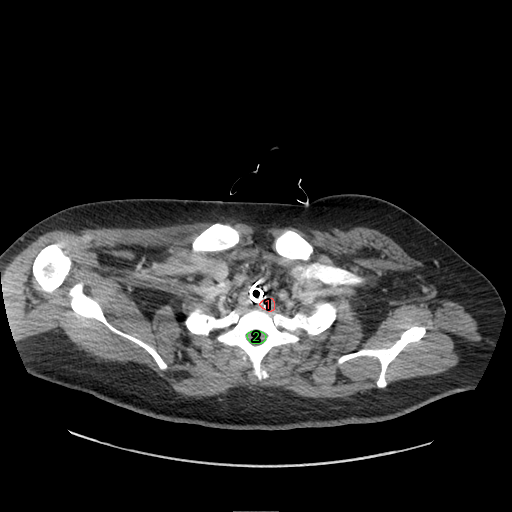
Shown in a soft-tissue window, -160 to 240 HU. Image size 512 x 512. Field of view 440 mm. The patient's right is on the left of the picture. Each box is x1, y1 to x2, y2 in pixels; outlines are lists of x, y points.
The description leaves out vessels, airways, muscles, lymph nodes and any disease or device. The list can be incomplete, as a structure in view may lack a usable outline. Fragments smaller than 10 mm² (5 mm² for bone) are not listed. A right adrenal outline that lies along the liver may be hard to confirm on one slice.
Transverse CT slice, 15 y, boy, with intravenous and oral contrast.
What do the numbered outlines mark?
1: esophagus
2: spinal canal
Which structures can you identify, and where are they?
| Organ or tissue | Where |
|---|---|
| Spinal canal | outline [253, 330, 259, 330, 263, 332, 266, 336, 265, 340, 261, 343, 250, 342, 246, 335, 248, 332] |
| Esophagus | outline [267, 298, 272, 298, 274, 301, 274, 309, 271, 311, 268, 311, 259, 305, 259, 303, 262, 300] |
| Skeleton | outline [49, 245, 58, 245, 62, 253, 70, 261, 70, 268, 63, 281, 50, 292, 43, 289, 38, 283, 32, 269, 33, 263, 38, 254]; outline [77, 284, 81, 284, 81, 292, 86, 297, 88, 297, 98, 304, 105, 320, 113, 328, 123, 334, 134, 337, 149, 346, 155, 351, 166, 366, 164, 368, 161, 368, 153, 356, 145, 348, 127, 337, 115, 332, 98, 319, 92, 317, 85, 317, 77, 314, 71, 306, 72, 296, 70, 295, 71, 289]; outline [322, 304, 329, 304, 335, 310, 335, 317, 327, 328, 317, 334, 311, 334, 303, 327, 292, 330, 280, 324, 275, 327, 280, 332, 295, 336, 297, 340, 272, 346, 267, 351, 259, 363, 260, 371, 266, 373, 265, 377, 263, 375, 259, 377, 256, 374, 253, 362, 243, 349, 238, 345, 230, 345, 218, 339, 232, 330, 238, 324, 236, 321, 227, 326, 213, 327, 207, 334, 193, 333, 186, 324, 190, 315, 197, 310, 200, 314, 216, 320, 231, 312, 236, 313, 239, 320, 245, 314, 255, 310, 267, 314, 272, 319, 276, 314, 292, 319, 297, 314, 308, 318, 316, 312, 317, 306] with a hole [251, 329, 260, 329, 268, 335, 261, 345, 253, 346, 247, 341, 245, 334]; outline [214, 224, 228, 226, 235, 230, 238, 235, 237, 242, 232, 246, 219, 250, 195, 250, 193, 247, 195, 239]; outline [288, 231, 295, 232, 311, 246, 312, 250, 307, 259, 287, 258, 277, 251, 276, 242, 278, 238]; outline [415, 326, 424, 328, 425, 333, 417, 341, 406, 344, 387, 365, 384, 373, 385, 385, 383, 386, 379, 386, 377, 384, 382, 366, 380, 360, 376, 356, 359, 355, 342, 362, 339, 361, 343, 356, 354, 354, 362, 350, 388, 349, 401, 338, 402, 334, 405, 331] |
| Outer skin contour | outline [338, 194, 372, 196, 401, 208, 451, 247, 495, 288, 503, 304, 503, 318, 485, 368, 471, 389, 376, 423, 273, 430, 222, 429, 137, 413, 89, 393, 41, 379, 26, 367, 12, 334, 2, 297, 0, 254, 45, 218, 72, 206, 120, 198, 292, 204] |